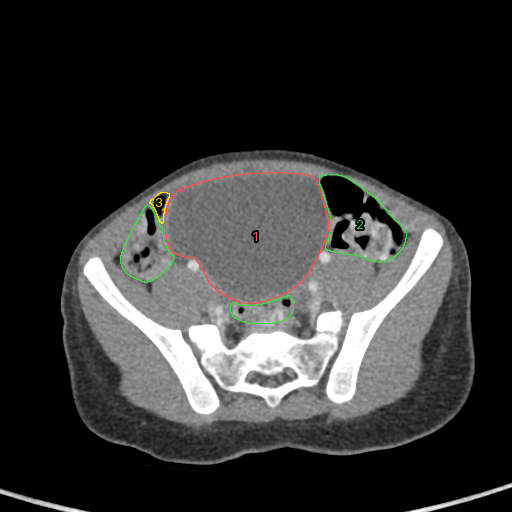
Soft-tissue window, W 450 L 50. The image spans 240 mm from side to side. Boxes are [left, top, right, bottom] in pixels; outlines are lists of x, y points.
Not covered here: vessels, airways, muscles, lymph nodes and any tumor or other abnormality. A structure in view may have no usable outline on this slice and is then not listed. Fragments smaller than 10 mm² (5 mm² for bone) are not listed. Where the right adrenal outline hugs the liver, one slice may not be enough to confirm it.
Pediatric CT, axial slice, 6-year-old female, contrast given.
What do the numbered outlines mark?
1: urinary bladder
2: large intestine
3: small intestine
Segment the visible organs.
Small intestine: [149, 192, 169, 223]
Large intestine: outline 146,205 152,208 158,223 162,227 165,244 174,257 170,265 160,275 144,282 124,271 120,263 120,255 134,224; [230, 295, 293, 323]; outline 326,174 342,175 354,181 375,197 404,228 405,242 395,256 378,262 325,248 331,220 319,177
Urinary bladder: outline 266,172 313,176 326,210 328,231 317,258 300,283 277,297 243,303 216,290 193,257 171,251 165,234 166,208 176,191 192,184 230,175
Bones: outline 94,257 99,258 113,284 139,312 163,327 178,329 181,332 201,372 217,396 219,404 212,412 199,413 191,406 178,376 158,347 113,307 84,274 85,265; outline 338,310 342,322 335,334 336,347 317,384 294,388 273,406 258,394 232,391 222,386 202,363 203,352 188,332 191,326 214,325 228,350 253,333 281,331 299,340 310,340 319,333 316,328 318,317 with a hole 286,366 291,367 298,377 277,388 245,381 251,371 268,374; outline 427,229 434,230 442,239 437,254 415,284 386,314 374,332 360,362 355,390 351,398 340,403 333,401 328,397 326,387 352,315 376,306 395,288 407,271 421,237
Skin surface: outline 261,148 315,154 369,176 429,206 441,214 459,235 470,270 474,377 461,409 436,431 405,445 362,454 328,455 280,449 218,464 190,465 163,461 110,442 91,431 81,420 70,390 61,317 64,275 76,246 106,215 176,168 210,154